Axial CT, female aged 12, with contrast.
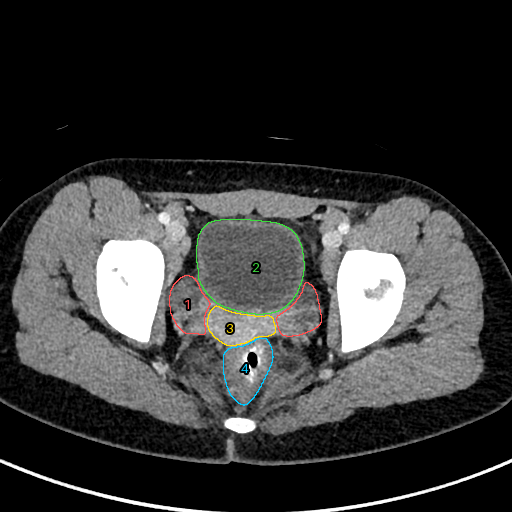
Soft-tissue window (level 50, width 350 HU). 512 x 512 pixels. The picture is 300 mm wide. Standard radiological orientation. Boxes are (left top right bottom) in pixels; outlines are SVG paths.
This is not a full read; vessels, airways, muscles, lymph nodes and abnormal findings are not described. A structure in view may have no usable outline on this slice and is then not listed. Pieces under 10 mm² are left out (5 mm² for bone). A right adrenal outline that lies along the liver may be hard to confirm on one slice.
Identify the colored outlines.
1: gonads
2: bladder
3: uterus with cervix
4: rectum
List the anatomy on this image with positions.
- Gonads: (169 275 210 334); (276 282 321 336)
- Bladder: outline M220 219L276 222L296 234L302 247L304 270L297 293L285 307L263 314L237 311L216 303L203 289L196 262L197 238L208 222Z
- Uterus with cervix: (207 305 275 345)
- Rectum: (223 338 273 405)
- Bone: outline M111 240H145L156 246L163 257V282L146 341H139L117 330L102 313L96 286V265L104 246Z; (226 418 253 432); outline M350 250L393 255L403 271L405 286L401 306L388 329L371 343L344 351L337 282L342 260Z
- Body surface (skin): outline M108 158H204L305 164L392 174L435 190L488 238L510 266V404L453 431L396 449L338 461L275 467L203 465L132 453L66 433L1 405V221L27 198L69 171Z